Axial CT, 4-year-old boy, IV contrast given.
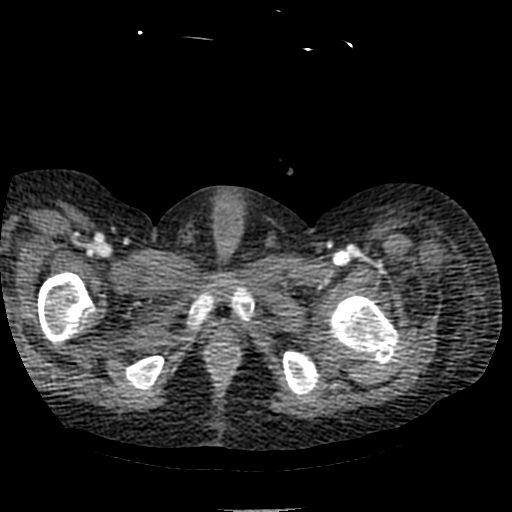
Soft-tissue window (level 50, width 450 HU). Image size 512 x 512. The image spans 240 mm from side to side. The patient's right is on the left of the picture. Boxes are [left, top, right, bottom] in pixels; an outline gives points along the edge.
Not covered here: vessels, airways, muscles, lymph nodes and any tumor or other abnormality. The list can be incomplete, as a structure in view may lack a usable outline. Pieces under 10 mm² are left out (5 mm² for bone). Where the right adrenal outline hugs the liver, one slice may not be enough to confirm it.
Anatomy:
Right proximal femur: outline 63,273 75,274 81,280 94,308 79,330 63,341 53,343 45,334 40,323 38,295 40,288 46,281; about 6.3 cm² on this slice
Rectum: [205, 341, 240, 382]; about 2.6 cm² on this slice
Left proximal femur: outline 353,296 360,296 372,302 398,334 392,356 381,363 372,353 358,351 342,344 331,331 330,322 335,307 343,300; about 6.6 cm² on this slice
Other bones: [126, 356, 163, 389]; [187, 294, 213, 328]; [232, 288, 255, 319]; [283, 352, 317, 393]
Outer skin contour: outline 49,168 84,173 124,202 153,215 211,186 248,188 307,218 316,217 353,194 381,184 409,182 434,188 467,212 485,238 495,261 501,290 501,321 493,349 483,370 472,383 411,421 354,439 304,449 154,448 113,441 72,427 58,417 36,386 1,303 1,210 12,184 20,175